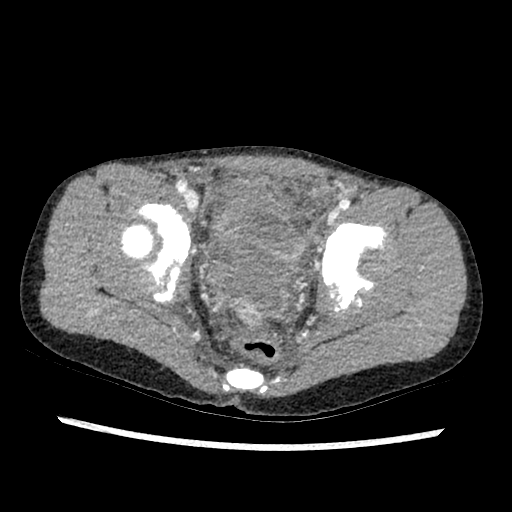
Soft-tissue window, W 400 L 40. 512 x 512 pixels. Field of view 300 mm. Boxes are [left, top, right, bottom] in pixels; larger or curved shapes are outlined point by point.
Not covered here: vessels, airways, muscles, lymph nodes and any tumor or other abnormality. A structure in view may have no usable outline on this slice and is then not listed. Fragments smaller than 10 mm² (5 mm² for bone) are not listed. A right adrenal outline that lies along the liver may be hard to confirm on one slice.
Axial CT, 10-year-old boy, IV contrast given.
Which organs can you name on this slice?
Head of the right femur, small bowel, rectum and bladder.
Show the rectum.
Outline 250,329 263,330 267,332 277,342 279,347 279,356 274,362 270,364 261,363 240,353 230,346 229,341 232,337 245,330.
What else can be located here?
- Head of the right femur: outline 135,224 145,226 150,231 152,237 152,247 149,252 142,257 131,256 126,253 122,247 122,236 124,231 129,226
- Small bowel: outline 241,197 253,198 268,204 294,225 305,242 305,247 297,259 287,261 258,249 238,255 221,246 216,235 218,220 226,206; outline 245,299 250,301 259,310 261,315 261,321 258,325 249,324 243,321 237,315 235,309 236,306 242,300; [311, 185, 330, 197]
- Bladder: outline 243,265 254,265 267,271 275,278 275,285 269,289 240,289 236,287 233,282 234,272 237,268
- Remaining bones: outline 146,204 170,206 180,216 189,233 187,256 179,267 179,273 170,299 164,301 155,299 157,283 148,269 157,259 158,253 163,246 163,239 158,232 157,224 139,212; outline 242,368 259,373 263,378 261,384 256,387 248,389 235,387 230,384 226,378 227,374 232,370; outline 341,224 378,226 384,232 384,236 379,246 366,247 361,252 357,262 357,273 360,277 371,282 371,287 359,289 345,308 335,310 332,306 334,298 328,292 322,276 322,260 327,239
- Body surface (skin): outline 230,146 278,146 304,150 414,186 448,208 465,230 481,283 481,321 466,355 435,379 359,405 318,415 266,417 197,405 141,389 66,360 44,346 24,320 20,280 32,234 52,192 73,174 109,160